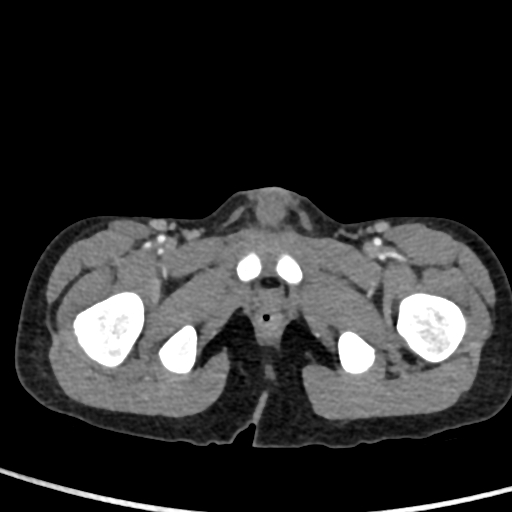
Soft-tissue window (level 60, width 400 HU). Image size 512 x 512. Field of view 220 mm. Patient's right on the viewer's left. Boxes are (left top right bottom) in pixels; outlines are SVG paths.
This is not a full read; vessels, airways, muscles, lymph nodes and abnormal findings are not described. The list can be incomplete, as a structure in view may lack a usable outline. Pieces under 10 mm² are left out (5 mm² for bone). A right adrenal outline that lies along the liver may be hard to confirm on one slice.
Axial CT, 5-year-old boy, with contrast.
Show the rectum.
Outline M261 305L271 306L279 312L281 318V323L279 327L276 329H264L258 326L255 321L254 315L256 310Z.
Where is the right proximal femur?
Outline M125 292L136 294L141 300L144 314L143 326L123 359L115 366H107L84 351L76 336L74 325L81 312Z.
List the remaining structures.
Left proximal femur: outline M413 294H430L444 298L456 305L463 315L464 331L461 339L454 350L441 361H429L419 355L397 329L400 304L407 296Z
Other bones: outline M186 325H190L194 329L196 334L195 359L193 365L187 372L177 373L169 370L162 363L159 351L174 334Z; (237 253 261 280); (276 255 302 283); outline M347 331L356 334L374 351V359L372 364L365 371L360 373H351L346 371L343 368L340 361L338 341L340 336Z
Skin surface: outline M262 187L295 192L342 220L438 217L458 222L479 235L510 273V405L478 423L423 438L350 448L270 449L246 439L220 445H193L115 433L52 411L29 394L20 381L15 364L19 315L32 271L46 247L60 232L80 220L95 216H200L239 192Z